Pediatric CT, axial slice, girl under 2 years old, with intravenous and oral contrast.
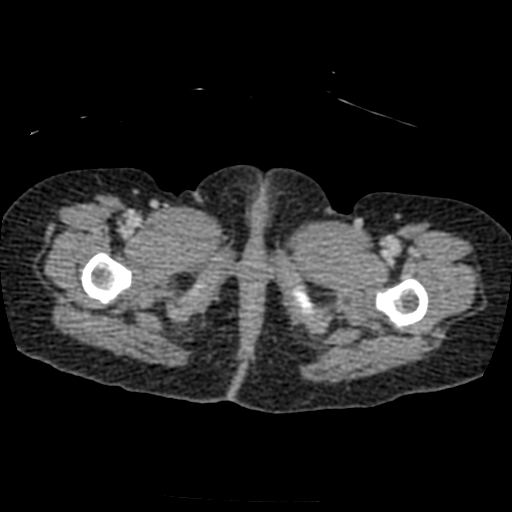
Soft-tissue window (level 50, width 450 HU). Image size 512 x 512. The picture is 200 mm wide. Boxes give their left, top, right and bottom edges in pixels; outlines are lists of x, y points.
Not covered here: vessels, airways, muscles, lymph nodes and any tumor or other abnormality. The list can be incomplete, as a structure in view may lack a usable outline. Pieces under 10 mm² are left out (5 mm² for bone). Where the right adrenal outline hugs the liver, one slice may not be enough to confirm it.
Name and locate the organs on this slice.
Right proximal femur: left=83, top=253, right=130, bottom=303. Left proximal femur: left=376, top=279, right=427, bottom=325. The other bones are at left=294, top=291, right=310, bottom=311. Outer skin contour at outline (237, 165) (300, 172) (315, 181) (335, 202) (344, 205) (380, 192) (450, 198) (475, 206) (510, 229) (511, 271) (506, 302) (510, 306) (481, 371) (454, 387) (408, 395) (378, 405) (274, 413) (228, 403) (193, 402) (122, 389) (56, 369) (23, 351) (1, 306) (5, 302) (0, 271) (1, 213) (21, 194) (50, 176) (78, 169) (131, 168) (169, 188) (178, 189) (190, 186) (217, 170).